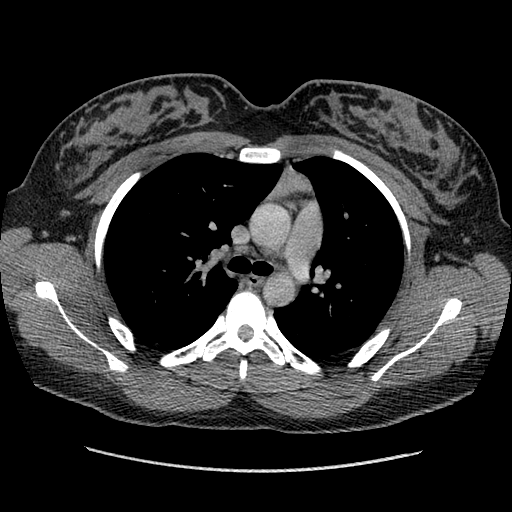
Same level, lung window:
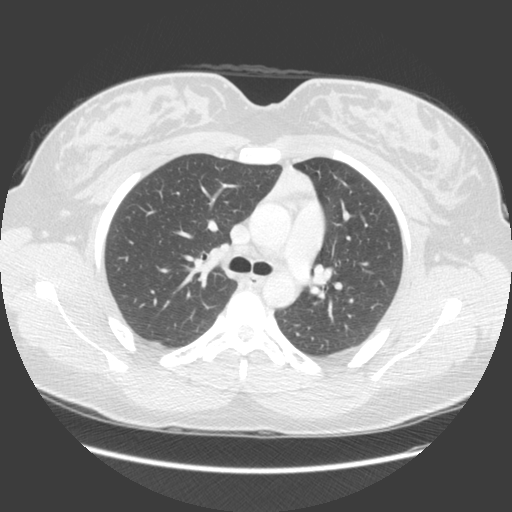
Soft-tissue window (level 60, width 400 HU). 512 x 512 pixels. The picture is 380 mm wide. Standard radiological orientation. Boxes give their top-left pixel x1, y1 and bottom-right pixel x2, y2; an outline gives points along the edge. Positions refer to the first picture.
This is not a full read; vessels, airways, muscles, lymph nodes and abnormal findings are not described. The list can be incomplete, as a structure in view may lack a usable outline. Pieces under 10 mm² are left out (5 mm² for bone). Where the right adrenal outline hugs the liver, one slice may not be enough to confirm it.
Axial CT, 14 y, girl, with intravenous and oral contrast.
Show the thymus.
Outline [290, 167, 296, 170, 305, 178, 310, 185, 310, 188, 306, 191, 294, 195, 271, 200, 270, 195, 275, 185, 283, 173].
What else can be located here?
- Right breast: outline [168, 76, 212, 76, 225, 81, 248, 106, 244, 123, 233, 128, 179, 133, 144, 144, 66, 196, 43, 197, 32, 190, 28, 182, 32, 161, 68, 117, 115, 88]
- Right lung: outline [184, 154, 210, 154, 253, 164, 255, 208, 232, 227, 227, 243, 213, 247, 205, 258, 185, 257, 193, 265, 182, 285, 197, 274, 197, 279, 204, 286, 208, 273, 218, 266, 237, 286, 215, 320, 197, 338, 186, 345, 167, 348, 158, 341, 143, 339, 122, 316, 106, 278, 104, 248, 110, 223, 126, 195, 145, 176] with a hole [223, 183, 232, 183, 234, 187, 223, 188] with a hole [211, 219, 218, 226, 214, 232, 207, 227] with a hole [181, 230, 190, 237, 181, 236, 178, 233]
- Vertebral canal: x1=239 y1=325 x2=252 y2=340
- Esophagus: x1=240 y1=275 x2=264 y2=287
- Left lung: outline [316, 156, 350, 166, 380, 192, 395, 215, 403, 248, 397, 290, 375, 328, 358, 345, 325, 357, 308, 355, 294, 346, 280, 330, 274, 316, 276, 309, 292, 303, 304, 287, 322, 298, 322, 288, 332, 275, 330, 267, 314, 264, 324, 238, 324, 213, 310, 178, 294, 166] with a hole [344, 210, 350, 215, 346, 220, 343, 218] with a hole [337, 281, 342, 285, 339, 290, 334, 286] with a hole [330, 302, 332, 303, 331, 317, 327, 312]
- Left breast: outline [316, 82, 378, 88, 418, 100, 441, 112, 469, 138, 487, 162, 495, 185, 496, 212, 482, 221, 457, 222, 436, 211, 413, 180, 397, 165, 365, 145, 326, 133, 284, 130, 280, 125, 284, 106, 302, 87]
- Bone: outline [41, 281, 47, 281, 52, 284, 56, 293, 57, 301, 67, 319, 87, 339, 82, 338, 69, 325, 55, 302, 49, 298, 42, 298, 37, 295, 35, 285, 36, 283]; x1=88 y1=341 x2=95 y2=345; outline [136, 173, 139, 175, 138, 178, 120, 200, 109, 220, 101, 242, 99, 264, 97, 264, 95, 259, 94, 245, 96, 239, 96, 231, 100, 218, 116, 190, 129, 177]; outline [103, 350, 109, 352, 127, 367, 123, 371, 111, 369, 108, 362, 108, 358, 102, 351]; outline [110, 318, 113, 318, 129, 330, 131, 333, 134, 349, 128, 349, 116, 337, 109, 324]; outline [244, 292, 254, 295, 260, 301, 265, 317, 271, 316, 288, 342, 317, 366, 315, 372, 307, 373, 296, 369, 289, 361, 277, 364, 260, 348, 243, 354, 233, 347, 227, 347, 210, 360, 197, 356, 190, 362, 174, 366, 162, 364, 165, 356, 197, 340, 220, 316, 225, 318, 233, 297] with a hole [242, 324, 247, 324, 253, 329, 253, 336, 247, 342, 243, 342, 237, 336, 238, 328] with a hole [264, 329, 280, 345, 282, 353, 264, 333] with a hole [221, 331, 225, 333, 207, 346, 206, 343]; x1=239 y1=361 x2=247 y2=378; x1=240 y1=148 x2=279 y2=162; outline [336, 151, 341, 152, 364, 165, 373, 172, 391, 192, 405, 218, 410, 240, 409, 247, 406, 243, 404, 231, 400, 220, 393, 207, 383, 193, 355, 167, 341, 159, 334, 157, 334, 153]; outline [384, 330, 388, 331, 387, 337, 373, 355, 357, 366, 350, 366, 350, 362, 361, 348, 368, 341]; outline [452, 298, 456, 298, 462, 303, 460, 310, 455, 317, 439, 325, 419, 347, 394, 361, 376, 380, 372, 379, 372, 376, 393, 357, 412, 348, 432, 330, 439, 319, 444, 306]
- Body surface (skin): outline [185, 72, 219, 76, 260, 106, 275, 104, 304, 83, 317, 79, 385, 86, 438, 108, 473, 137, 493, 170, 501, 211, 510, 227, 511, 282, 495, 344, 479, 379, 465, 397, 451, 405, 379, 429, 294, 435, 271, 429, 143, 427, 113, 419, 54, 395, 35, 383, 18, 349, 1, 294, 1, 218, 8, 197, 25, 177, 48, 135, 82, 104, 133, 80]